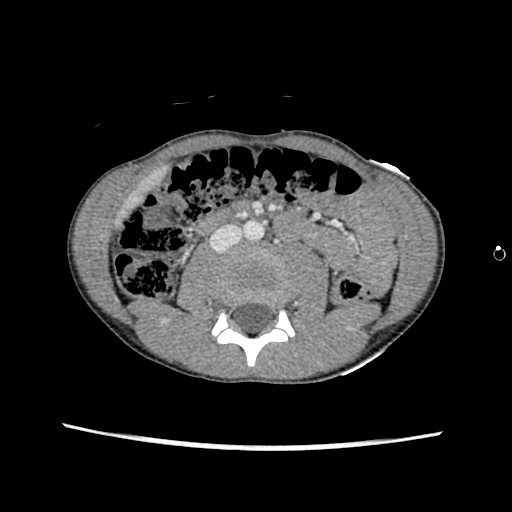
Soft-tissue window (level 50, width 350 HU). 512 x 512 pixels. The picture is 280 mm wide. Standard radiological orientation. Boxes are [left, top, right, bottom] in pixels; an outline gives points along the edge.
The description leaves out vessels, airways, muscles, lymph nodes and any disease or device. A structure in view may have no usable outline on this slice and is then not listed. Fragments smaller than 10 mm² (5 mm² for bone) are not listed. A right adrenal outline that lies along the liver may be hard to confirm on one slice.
Axial CT, 7-year-old male, IV contrast given.
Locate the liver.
Outline 163,166 168,167 164,174 123,217 122,221 117,227 116,219 118,212 126,198 140,182 151,173.
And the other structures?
Large bowel: outline 238,144 275,145 335,160 358,172 364,184 358,193 347,197 305,196 298,201 284,203 243,196 228,201 208,212 195,225 177,267 175,289 169,299 134,298 123,293 114,277 111,254 125,220 135,209 152,209 159,205 156,189 180,160 204,150; [329, 273, 373, 305]
Gallbladder: [141, 211, 167, 229]
Small bowel: [141, 191, 159, 207]; outline 242,199 249,199 251,205 249,207 240,209 232,217 223,222 208,234 203,236 197,234 197,226 204,218 219,208; outline 366,187 376,194 389,214 397,250 397,262 389,287 378,297 374,294 373,285 363,276 333,269 309,246 278,236 272,227 277,214 295,210 317,224 351,237 351,229 344,220 305,207 301,202 309,198 350,199
Bone: outline 281,312 286,315 294,331 293,336 289,335 285,341 270,341 266,343 258,352 252,366 248,365 246,353 240,345 236,343 219,343 217,340 218,337 212,333 212,330 220,315 223,314 226,318 227,326 229,328 248,339 256,339 277,328 276,324 279,320 279,315
Body surface (skin): outline 202,130 255,135 306,130 325,134 367,158 397,168 427,197 443,226 445,260 441,278 423,312 387,350 354,371 316,383 221,383 191,377 147,359 119,339 91,310 74,283 67,256 70,222 81,198 111,168 169,140